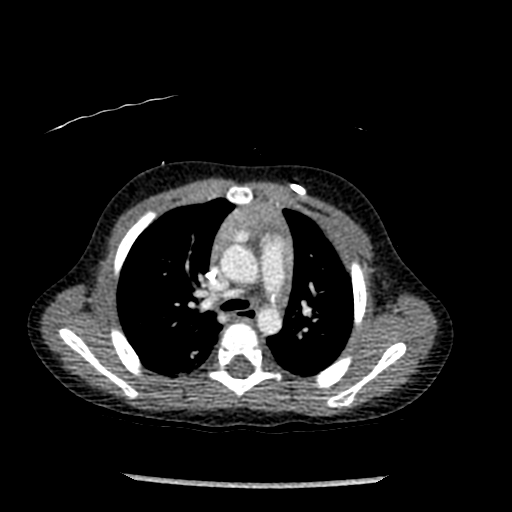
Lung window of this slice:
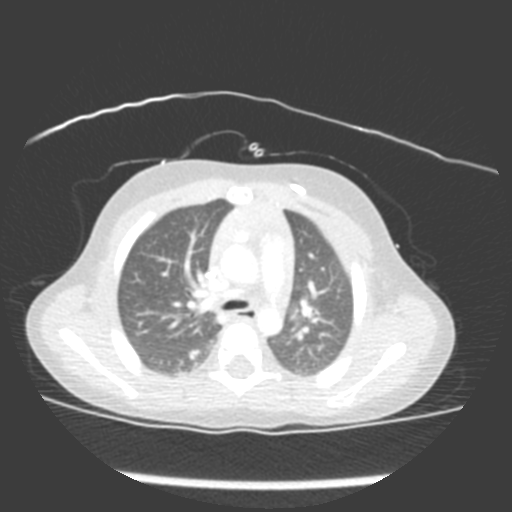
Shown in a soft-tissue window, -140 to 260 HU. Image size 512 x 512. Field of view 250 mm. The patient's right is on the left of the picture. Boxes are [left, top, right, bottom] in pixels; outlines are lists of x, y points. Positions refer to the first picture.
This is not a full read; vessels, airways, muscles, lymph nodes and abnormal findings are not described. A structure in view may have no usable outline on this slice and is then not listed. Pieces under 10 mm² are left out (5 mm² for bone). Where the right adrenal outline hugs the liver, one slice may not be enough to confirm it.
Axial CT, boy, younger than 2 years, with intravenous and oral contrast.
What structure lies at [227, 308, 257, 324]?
Esophagus.
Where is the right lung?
Outline 218,198 226,200 231,209 213,235 207,269 198,271 194,280 187,259 183,268 191,287 187,307 197,315 213,313 221,328 210,342 206,355 195,360 189,369 173,373 151,369 142,362 120,320 118,284 124,263 140,235 166,213.
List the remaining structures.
Vertebral canal: [228, 356, 251, 378]
Left lung: outline 287,209 300,212 316,223 338,253 351,283 353,319 347,342 328,366 311,375 294,373 282,367 267,344 268,337 282,327 292,284 293,242 284,217
Thymus: outline 246,204 269,206 281,213 292,244 292,275 289,287 286,285 285,278 284,238 276,231 259,227 241,227 215,255 211,253 214,239 225,218 236,207
Bone: outline 64,328 68,329 75,334 84,343 89,351 103,367 125,382 137,394 133,397 127,395 120,386 100,372 80,353 67,344 60,335 59,331; outline 113,331 119,332 124,337 137,356 139,365 138,372 136,374 130,371 120,359 112,341 111,334; outline 149,212 153,213 154,216 132,242 117,272 114,266 114,262 120,243 128,231; outline 234,324 244,324 254,332 257,343 253,348 255,350 258,349 261,353 261,362 259,366 261,371 279,374 280,376 279,379 276,377 263,379 240,395 210,376 212,372 223,370 232,378 245,379 256,370 256,367 243,353 235,354 223,366 221,366 219,362 219,350 221,348 226,352 228,350 222,345 224,334 226,330; [227, 187, 251, 203]; outline 348,357 350,359 349,364 341,377 336,382 327,387 320,387 317,381 318,376 324,370 336,362; outline 400,342 405,346 405,351 396,360 362,385 354,394 353,399 349,404 335,406 331,406 328,404 328,400 330,398 349,389 367,376 381,359 385,351 392,345; [351, 264, 366, 322]
Body surface (skin): outline 177,161 302,165 326,170 355,186 377,212 401,258 440,301 451,321 449,354 429,387 405,407 374,419 274,427 209,427 136,417 94,405 68,390 43,364 31,343 28,332 30,311 41,294 79,258 114,195 138,174